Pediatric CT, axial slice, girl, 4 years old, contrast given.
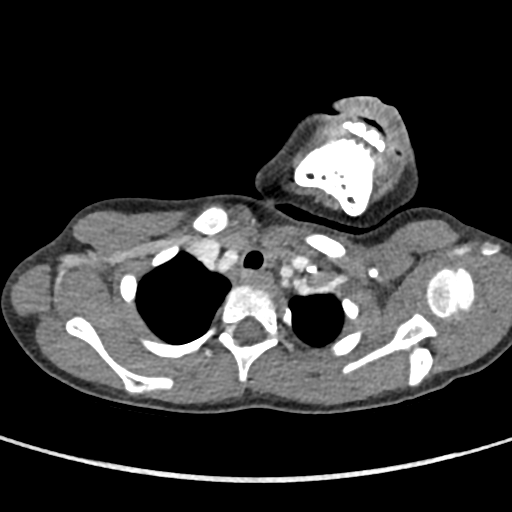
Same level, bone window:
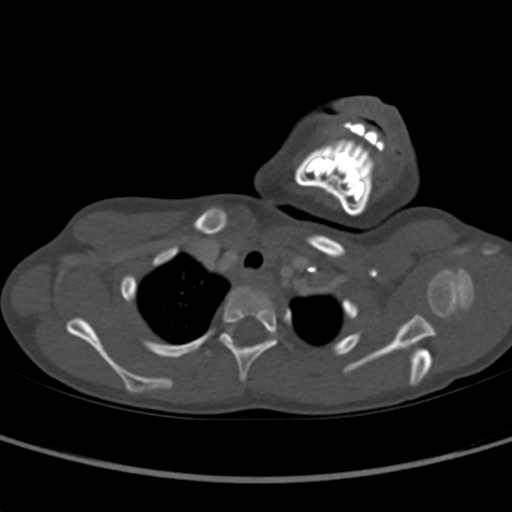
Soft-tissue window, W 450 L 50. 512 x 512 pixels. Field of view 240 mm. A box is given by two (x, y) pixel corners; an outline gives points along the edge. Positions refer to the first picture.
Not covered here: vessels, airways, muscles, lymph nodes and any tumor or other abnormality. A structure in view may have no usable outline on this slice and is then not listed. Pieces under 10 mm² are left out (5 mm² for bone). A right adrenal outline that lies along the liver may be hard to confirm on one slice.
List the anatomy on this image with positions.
Right lung: outline (182, 252) (211, 274) (224, 278) (229, 288) (213, 312) (207, 328) (198, 337) (184, 343) (171, 343) (148, 324) (138, 309) (136, 297) (145, 276). Spinal canal at (238, 321)-(260, 341). The esophagus is at (239, 270)-(273, 287). The left lung is at (290, 296)-(341, 345). Skeleton: outline (75, 317) (80, 317) (89, 323) (107, 354) (118, 365) (139, 376) (168, 378) (172, 381) (171, 386) (169, 388) (155, 388) (149, 390) (144, 389) (142, 391) (135, 392) (131, 392) (126, 389) (120, 376) (89, 343) (67, 331) (67, 322); (120, 275)-(136, 302); outline (210, 330) (212, 330) (213, 332) (197, 349) (185, 353) (179, 357) (160, 356) (148, 349) (143, 342) (144, 340) (147, 340) (171, 346) (180, 346) (202, 337); (152, 245)-(178, 265); (193, 208)-(226, 234); outline (230, 328) (230, 335) (233, 340) (233, 343) (241, 348) (246, 346) (253, 346) (274, 337) (277, 340) (275, 345) (263, 351) (251, 362) (247, 369) (244, 380) (240, 379) (238, 363) (234, 355) (219, 339) (220, 335); outline (243, 286) (247, 286) (252, 291) (260, 291) (267, 295) (275, 314) (276, 332) (273, 335) (255, 316) (251, 314) (245, 315) (235, 322) (224, 321) (224, 308) (230, 293) (236, 288); outline (342, 138) (352, 139) (356, 144) (360, 143) (365, 149) (369, 149) (369, 155) (374, 161) (371, 191) (365, 208) (357, 215) (347, 213) (338, 200) (323, 189) (301, 186) (294, 177) (296, 168) (310, 152) (331, 140); (306, 235)-(345, 257); (333, 332)-(360, 355); outline (346, 121) (350, 121) (352, 123) (361, 122) (364, 124) (367, 131) (370, 129) (375, 130) (379, 134) (380, 139) (384, 143) (383, 150) (379, 151) (375, 146) (362, 137) (352, 133) (347, 129) (342, 132) (342, 124); (342, 299)-(358, 318); outline (415, 314) (419, 314) (433, 327) (436, 332) (434, 336) (426, 336) (407, 348) (394, 350) (368, 361) (348, 372) (345, 373) (343, 371) (343, 369) (348, 364) (355, 362) (388, 344) (394, 338) (398, 328) (411, 319); (409, 348)-(432, 385); (427, 268)-(473, 317). Outer skin contour at outline (358, 96) (387, 104) (401, 118) (416, 170) (417, 197) (423, 204) (510, 240) (511, 347) (510, 351) (484, 368) (425, 395) (367, 410) (336, 414) (301, 414) (269, 409) (178, 413) (105, 400) (62, 383) (30, 358) (1, 321) (1, 283) (83, 209) (97, 202) (123, 197) (183, 199) (245, 192) (303, 120).